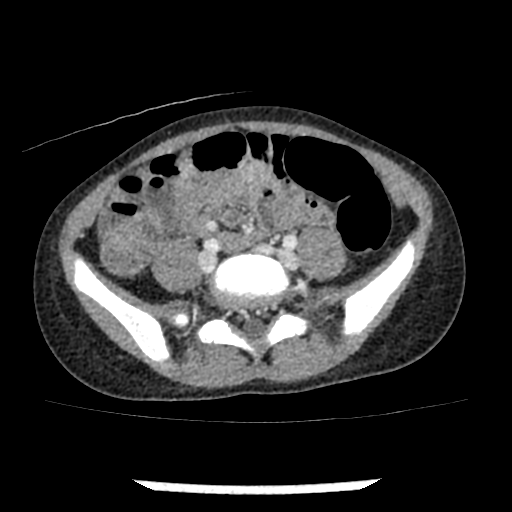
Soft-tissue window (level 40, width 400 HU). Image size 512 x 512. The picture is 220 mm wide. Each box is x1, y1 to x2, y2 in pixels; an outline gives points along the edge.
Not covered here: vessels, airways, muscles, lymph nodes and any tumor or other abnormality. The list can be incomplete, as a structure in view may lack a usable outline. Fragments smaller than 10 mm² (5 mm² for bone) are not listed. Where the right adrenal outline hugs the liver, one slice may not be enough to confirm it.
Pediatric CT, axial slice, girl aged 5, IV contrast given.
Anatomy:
[{"structure": "small intestine", "location": ["outline [238, 130, 289, 136, 282, 153, 285, 174, 294, 184, 334, 207, 332, 226, 311, 225, 286, 230, 235, 254, 221, 251, 219, 242, 213, 237, 190, 234, 158, 236, 145, 207, 151, 179, 149, 160, 214, 134] with a hole [237, 203, 247, 205, 254, 213, 254, 229, 249, 234, 211, 233, 205, 225, 208, 221, 220, 219, 233, 227, 247, 219, 237, 210]"], "area": "about 27.8 cm² on this slice"},
{"structure": "large intestine", "location": ["outline [138, 168, 145, 169, 148, 175, 143, 211, 157, 242, 146, 264, 138, 272, 130, 276, 121, 276, 110, 272, 102, 262, 97, 219, 120, 177, 127, 171]", "outline [301, 134, 346, 144, 375, 169, 385, 186, 392, 209, 391, 230, 380, 249, 367, 254, 347, 250, 336, 230, 336, 207, 290, 178, 285, 168, 284, 152, 291, 139]"], "area": "about 22.7 cm² on this slice"},
{"structure": "skeleton", "location": ["outline [77, 260, 82, 261, 112, 293, 126, 303, 147, 313, 159, 324, 168, 353, 167, 357, 155, 360, 148, 356, 124, 325, 110, 311, 76, 286, 74, 275, 75, 262]", "outline [213, 320, 223, 320, 228, 325, 231, 332, 239, 338, 243, 339, 251, 349, 226, 343, 202, 341, 198, 333, 199, 331, 206, 323]", "x1=215 y1=254 x2=287 y2=295", "x1=268 y1=314 x2=305 y2=343", "outline [408, 242, 413, 247, 413, 260, 409, 271, 364, 328, 359, 332, 346, 333, 344, 324, 346, 318, 346, 300, 382, 273]"]},
{"structure": "outer skin contour", "location": ["outline [243, 105, 282, 106, 321, 116, 406, 156, 435, 180, 454, 213, 464, 254, 463, 292, 451, 325, 428, 352, 403, 367, 306, 391, 147, 402, 119, 399, 90, 388, 56, 358, 44, 338, 36, 314, 34, 264, 49, 217, 80, 183, 152, 132, 191, 114]"]}]